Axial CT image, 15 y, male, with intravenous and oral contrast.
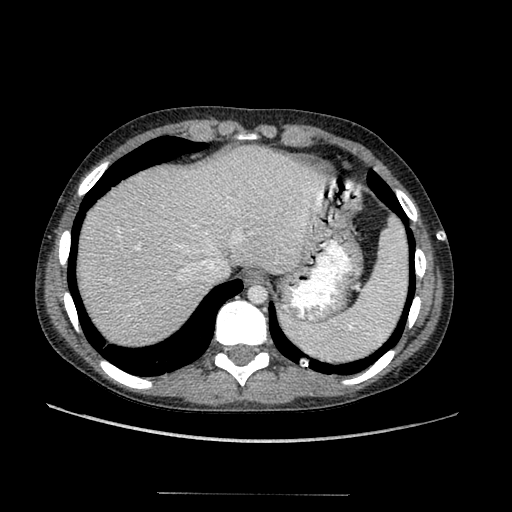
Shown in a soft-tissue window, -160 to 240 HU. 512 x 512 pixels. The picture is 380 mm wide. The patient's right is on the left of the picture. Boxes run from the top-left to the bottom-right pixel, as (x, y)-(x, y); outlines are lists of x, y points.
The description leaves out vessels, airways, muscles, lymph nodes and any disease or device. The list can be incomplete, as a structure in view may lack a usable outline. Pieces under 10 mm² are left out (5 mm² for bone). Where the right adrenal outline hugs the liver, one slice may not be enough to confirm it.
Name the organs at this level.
Right lung, liver, spinal canal, esophagus, left lung, spleen and stomach.
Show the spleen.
Outline (391, 215) (401, 223) (407, 248) (406, 293) (393, 329) (378, 348) (358, 359) (334, 363) (312, 357) (286, 336) (278, 322) (277, 311) (303, 325) (324, 324) (347, 312) (370, 277) (381, 234); about 41.0 cm² on this slice.
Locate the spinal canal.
Outline (240, 343) (249, 345) (255, 351) (254, 355) (245, 363) (238, 363) (228, 354) (228, 351) (231, 347).
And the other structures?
- Right lung: outline (161, 136) (174, 136) (190, 142) (200, 142) (204, 144) (204, 147) (198, 151) (180, 153) (171, 159) (154, 163) (121, 178) (86, 209) (79, 226) (75, 248) (75, 285) (83, 309) (103, 341) (98, 350) (88, 340) (82, 328) (68, 284) (68, 261) (73, 245) (74, 221) (84, 197) (115, 162) (143, 144); outline (233, 280) (241, 282) (241, 290) (219, 306) (215, 314) (211, 338) (203, 352) (192, 361) (170, 371) (165, 370) (158, 375) (137, 375) (124, 370) (103, 355) (102, 351) (110, 345) (131, 350) (157, 346) (178, 332) (217, 286); about 42.0 cm² on this slice
- Liver: outline (242, 143) (272, 150) (325, 173) (311, 205) (298, 261) (283, 273) (247, 264) (232, 265) (227, 280) (213, 285) (185, 321) (165, 338) (142, 346) (111, 343) (90, 317) (77, 279) (78, 243) (87, 212) (106, 193) (138, 172) (158, 165) (198, 164); about 176.2 cm² on this slice
- Esophagus: outline (252, 270) (258, 271) (263, 275) (263, 283) (249, 285) (244, 284) (243, 278) (245, 273); about 1.5 cm² on this slice
- Left lung: outline (272, 311) (274, 312) (275, 320) (283, 335) (301, 353) (296, 360) (287, 357) (276, 346) (272, 338) (272, 334) (270, 332) (270, 317); outline (403, 318) (401, 334) (394, 344) (388, 349) (386, 349) (375, 360) (358, 371) (354, 371) (352, 373) (338, 373) (335, 371) (325, 373) (323, 371) (317, 371) (311, 367) (311, 362) (315, 360) (323, 364) (328, 364) (335, 367) (343, 364) (349, 364) (351, 362) (357, 362) (359, 360) (364, 360) (366, 358) (373, 356) (390, 339); outline (371, 171) (373, 171) (389, 187) (389, 189) (397, 199) (405, 217) (404, 221) (372, 190) (368, 184) (368, 174); (409, 235)-(413, 250); (409, 283)-(412, 297); about 12.0 cm² on this slice
- Stomach: outline (333, 174) (352, 176) (363, 189) (361, 209) (348, 226) (361, 250) (362, 267) (348, 290) (348, 303) (340, 313) (318, 322) (302, 322) (292, 318) (284, 309) (277, 283) (299, 264) (316, 197) (325, 179); about 44.2 cm² on this slice
- Skeleton: outline (65, 231) (67, 231) (69, 234) (69, 252) (63, 264) (60, 262) (59, 259) (59, 241) (62, 234); outline (66, 293) (70, 296) (76, 311) (77, 329) (72, 323) (65, 308) (63, 298) (64, 294); outline (104, 163) (107, 164) (98, 179) (87, 191) (80, 194) (79, 188) (85, 178) (97, 167); outline (103, 361) (111, 364) (127, 374) (146, 380) (150, 382) (151, 385) (147, 388) (134, 388) (127, 386) (114, 379) (104, 371) (101, 366) (101, 363); outline (262, 352) (266, 353) (268, 356) (267, 365) (253, 371) (247, 377) (243, 385) (240, 384) (227, 370) (218, 366) (215, 363) (215, 357) (218, 354) (222, 353) (236, 366) (245, 366); outline (235, 301) (246, 302) (262, 314) (265, 320) (265, 339) (260, 343) (253, 345) (246, 343) (226, 345) (216, 338) (217, 319) (221, 309) (226, 304); (239, 135)-(255, 139); outline (389, 351) (392, 351) (394, 353) (392, 358) (388, 364) (377, 373) (357, 383) (344, 383) (345, 380) (356, 378) (365, 373) (382, 356); outline (397, 191) (400, 191) (405, 194) (413, 204) (417, 214) (415, 220) (410, 218) (402, 207) (398, 199); outline (416, 297) (420, 299) (420, 308) (415, 321) (410, 326) (408, 316) (412, 303); outline (419, 249) (423, 253) (426, 260) (426, 267) (423, 275) (421, 276) (417, 274) (415, 267) (415, 255) (416, 251)
- Outer skin contour: outline (186, 106) (283, 108) (335, 116) (368, 129) (405, 162) (423, 187) (441, 223) (453, 268) (453, 301) (445, 333) (433, 356) (418, 372) (389, 391) (340, 407) (286, 413) (196, 413) (160, 409) (120, 397) (84, 376) (53, 348) (38, 318) (35, 281) (42, 239) (64, 188) (92, 149) (113, 131) (145, 114)